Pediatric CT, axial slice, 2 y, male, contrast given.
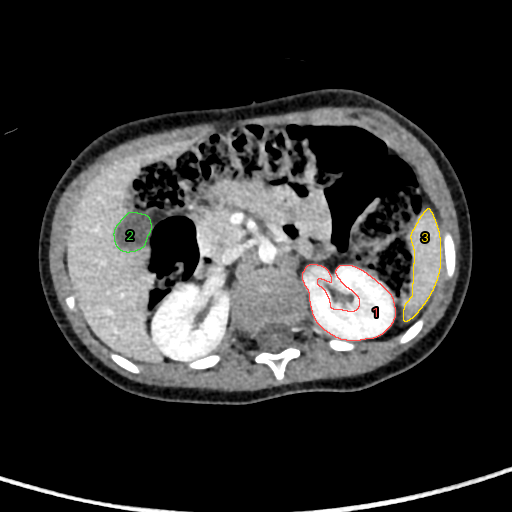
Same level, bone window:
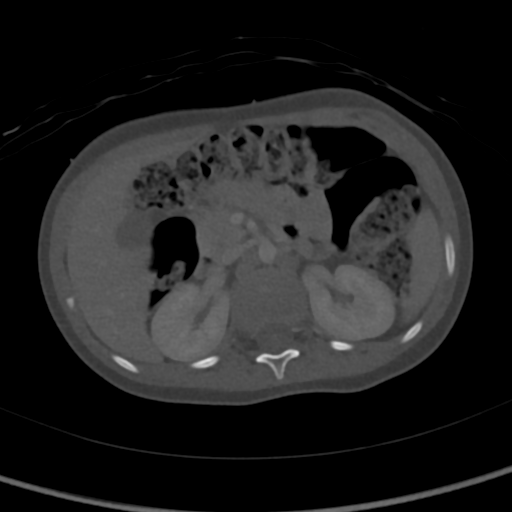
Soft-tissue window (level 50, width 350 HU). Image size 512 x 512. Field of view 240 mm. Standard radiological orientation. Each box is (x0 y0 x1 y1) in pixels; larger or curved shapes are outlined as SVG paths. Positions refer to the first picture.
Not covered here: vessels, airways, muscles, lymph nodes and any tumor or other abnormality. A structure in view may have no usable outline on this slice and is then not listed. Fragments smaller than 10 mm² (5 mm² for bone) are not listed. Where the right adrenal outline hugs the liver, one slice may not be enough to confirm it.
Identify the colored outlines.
1: left kidney
2: gallbladder
3: spleen
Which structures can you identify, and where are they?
| Organ or tissue | Where |
|---|---|
| Liver | outline M192 139L174 151L146 161L137 169L121 195L120 205L125 212L111 231L113 245L120 252L147 249L140 265L148 277L143 305V334L161 354L162 361H142L107 345L84 317L70 276V228L86 188L100 171L128 157Z; area 24.5 cm² |
| Gallbladder | (113 212 151 252); area 2.7 cm² |
| Large bowel | outline M294 122L363 125L383 138L417 174L423 187L424 204L409 233L412 251L409 296L397 305L393 294L372 274L335 254L328 240L331 229L328 205L317 187L295 180L271 185L260 176L223 178L207 186L182 210L196 224L200 252L191 278L178 286L151 314H147L145 301L150 279L142 265L148 254L152 219L147 213L129 210L122 204L126 188L140 167L173 154L215 130L238 126L262 145L267 139L269 124Z; area 60.0 cm² |
| Right kidney | outline M185 284H193L199 289L191 317L193 329H196L207 317L220 291L227 292L229 297L228 317L223 336L212 350L194 359L176 360L165 355L156 346L152 338L151 326L154 315L162 304Z; area 8.8 cm² |
| Duodenum | outline M200 227L205 237L211 243L221 246L223 250L219 264L203 279L198 280L195 276V273L200 264L202 253L198 237V229Z; area 1.7 cm² |
| Small bowel | outline M253 178H261L270 186L299 182L320 191L330 222L326 238L333 249L327 259H307L291 247L279 243L255 216L201 197L205 189L218 181H248Z; area 13.0 cm² |
| Pancreas | (203 208 244 245); area 2.4 cm² |
| Stomach | (242 122 266 143) |
| Vertebral canal | (257 321 293 352) |
| Left kidney | outline M309 264L321 265L328 270L331 282L319 278L317 283L325 290L332 308L348 311L358 307L359 299L340 281L335 270L339 265H352L366 272L393 298L395 317L391 325L376 337L360 340L340 339L324 330L312 314L309 293L302 280V272Z; area 10.1 cm² |
| Spleen | outline M427 208L432 212L439 231V273L433 290L425 303L412 318L404 321L403 309L405 303L412 295L413 282L414 250L410 235L418 219Z; area 5.5 cm² |
| Bone | (112 355 138 372); (190 355 219 368); outline M288 348L298 350L299 355L297 357H293L286 363L283 372V377L281 379H278L276 377L273 370L268 364L260 363L255 360L256 357L261 353L279 354Z; (330 339 353 350); (401 321 422 342); (444 235 455 275) |
| Body surface (skin) | outline M322 88L361 92L406 116L439 147L461 185L471 224V273L459 312L441 342L416 365L364 389L302 392L241 405L150 399L121 389L97 373L72 348L54 320L42 289L38 267V242L44 212L70 163L93 140L132 120L176 110L250 104Z |